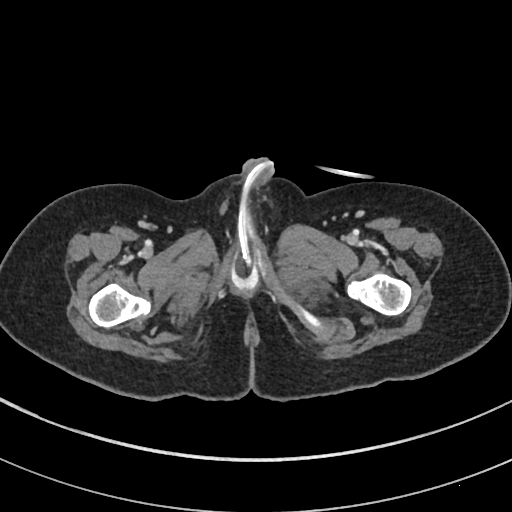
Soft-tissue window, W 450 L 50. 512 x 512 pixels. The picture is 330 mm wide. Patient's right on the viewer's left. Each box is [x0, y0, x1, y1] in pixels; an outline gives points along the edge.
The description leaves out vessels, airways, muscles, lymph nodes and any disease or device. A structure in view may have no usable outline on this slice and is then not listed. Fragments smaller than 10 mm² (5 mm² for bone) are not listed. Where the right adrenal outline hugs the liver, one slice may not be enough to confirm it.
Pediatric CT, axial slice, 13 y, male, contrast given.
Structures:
| Organ or tissue | Where |
|---|---|
| Right proximal femur | [89, 284, 150, 325]; about 7.1 cm² on this slice |
| Left proximal femur | [348, 274, 410, 314]; about 7.5 cm² on this slice |
| Other bones | [304, 312, 318, 325] |
| Outer skin contour | outline 258,158 267,160 281,176 307,192 319,192 348,181 367,185 380,180 426,188 451,199 485,229 510,267 510,316 477,351 425,377 389,381 294,401 275,401 257,395 228,401 191,397 161,401 132,399 67,374 30,353 1,330 1,256 27,224 50,203 70,192 102,184 130,184 169,198 186,198 |